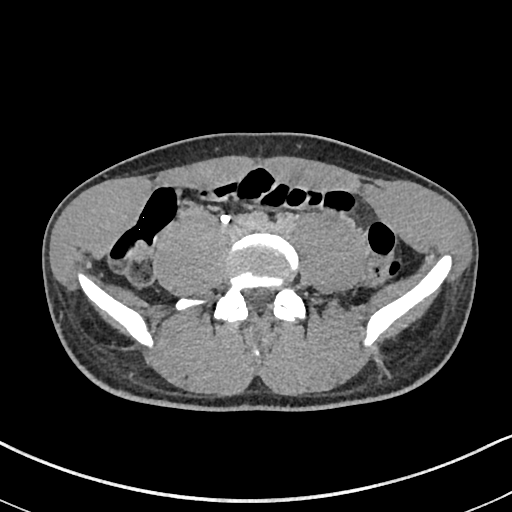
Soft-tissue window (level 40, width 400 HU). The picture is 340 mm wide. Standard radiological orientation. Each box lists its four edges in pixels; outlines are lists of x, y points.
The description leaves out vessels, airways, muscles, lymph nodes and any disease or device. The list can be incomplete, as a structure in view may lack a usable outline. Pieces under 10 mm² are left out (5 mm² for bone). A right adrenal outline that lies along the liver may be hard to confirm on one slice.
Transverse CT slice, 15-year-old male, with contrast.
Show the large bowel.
Outline (162, 185) (174, 187) (177, 197) (177, 215) (157, 238) (154, 249) (156, 273) (153, 281) (147, 286) (138, 287) (123, 273) (116, 274) (110, 269) (107, 260) (108, 250) (114, 240) (133, 224) (152, 190); left=363, top=220, right=401, bottom=288.
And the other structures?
Small bowel: outline (256, 166) (265, 167) (276, 178) (291, 186) (319, 191) (331, 189) (350, 191) (356, 199) (355, 207) (348, 213) (338, 213) (327, 209) (265, 207) (250, 200) (235, 201) (230, 197) (223, 200) (198, 197) (200, 190) (239, 180)
Bone: outline (80, 274) (85, 276) (116, 301) (136, 312) (142, 319) (146, 330) (151, 337) (152, 344) (150, 346) (138, 341) (122, 324) (90, 299) (80, 284) (78, 277); left=176, top=298, right=202, bottom=309; outline (246, 272) (250, 272) (253, 276) (279, 278) (282, 282) (279, 285) (243, 287) (239, 292) (244, 299) (248, 312) (244, 319) (229, 322) (226, 319) (215, 317) (214, 312) (217, 303) (232, 286) (230, 280) (233, 277); outline (254, 233) (273, 234) (285, 240) (294, 249) (297, 255) (297, 267) (295, 269) (292, 269) (288, 260) (281, 252) (277, 249) (265, 245) (249, 245) (241, 249) (233, 251) (232, 250) (232, 246) (238, 240); left=273, top=289, right=305, bottom=321; outline (447, 255) (451, 259) (450, 268) (437, 288) (396, 318) (369, 345) (366, 345) (364, 341) (367, 335) (367, 326) (370, 318) (378, 310) (415, 287) (433, 267)
Body surface (skin): outline (223, 132) (299, 132) (338, 140) (424, 176) (460, 202) (469, 214) (477, 236) (479, 255) (475, 291) (461, 338) (448, 360) (432, 377) (392, 398) (331, 409) (196, 411) (116, 396) (93, 383) (73, 363) (54, 328) (44, 290) (42, 242) (52, 214) (80, 184) (123, 160) (179, 140)